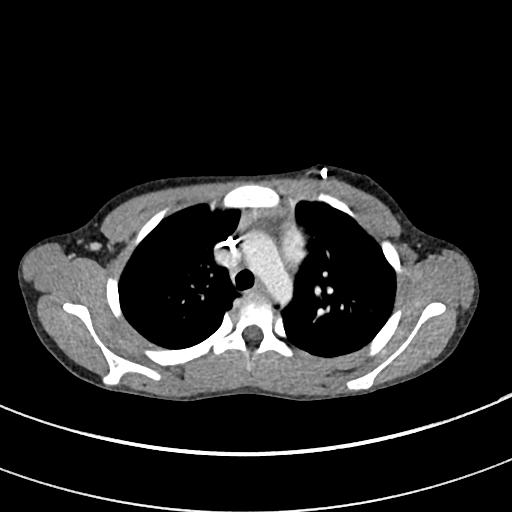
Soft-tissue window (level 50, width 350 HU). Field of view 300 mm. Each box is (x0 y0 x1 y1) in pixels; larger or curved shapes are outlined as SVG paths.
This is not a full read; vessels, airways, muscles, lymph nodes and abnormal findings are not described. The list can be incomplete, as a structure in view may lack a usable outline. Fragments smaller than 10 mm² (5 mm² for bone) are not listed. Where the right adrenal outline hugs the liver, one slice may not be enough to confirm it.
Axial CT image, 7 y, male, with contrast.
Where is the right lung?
Outline M199 204H204L211 212L237 211L239 218L235 228L213 244L211 253L214 263L225 270L234 287L237 274L243 270L251 273L253 283L245 289H236L231 306L223 313L219 326L206 338L187 347H165L145 337L129 322L120 306L118 285L140 243L166 218Z.
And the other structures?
- Spinal canal: (242 325 262 343)
- Left lung: outline M301 202L325 204L354 220L380 248L395 275L393 305L385 322L369 341L347 353L330 356L311 353L295 345L284 328L282 311L294 298L296 278L311 254L309 246L315 237L307 225L298 220L296 210Z with a hole M317 283L323 287L331 285L334 292L330 296L323 292L322 299H318L313 293V286Z with a hole M328 304L330 311L314 321L316 309Z
- Thymus: outline M270 208H283L286 211V213L283 216H269L257 218L241 232L242 218L243 214L246 211Z
- Esophagus: (253 281 265 293)
- Bones: outline M65 303L84 306L90 316L94 333L108 350L118 357L149 368L159 375V379H154L145 374L135 371H126L120 376L116 383H106L104 381V378L110 372L109 364L106 357L84 322L78 316L67 312L63 308V305Z; (107 279 119 315); outline M162 211H164V213L156 225L140 240L136 241L141 229L155 215Z; outline M250 304H254L257 307L263 305L269 307L272 316L271 331L291 352L290 355H284L273 349L258 352L264 334L262 329L255 323L247 325L241 332L245 346L244 350L228 348L216 353L214 346L211 345L205 353L197 357L185 362L166 365L154 361L146 353L147 351L182 350L195 346L207 339L220 327L226 314L232 325L226 334L228 336L235 331L243 309Z; (224 185 277 207); (275 318 284 335); outline M320 195L329 196L343 203L352 214L333 206L323 199H320Z; outline M435 302L443 304L445 306V309L440 314L429 317L420 325L409 343L376 374L369 387H360L355 389L350 388L348 386V382L365 376L390 357L409 337L425 308L429 304Z; outline M398 311L400 312V316L394 332L384 346L379 351L372 354L371 346L373 340L388 320Z; (382 243 399 270)
- Skin surface: outline M315 165L336 166L369 177L394 199L417 227L454 245L471 262L478 283L475 310L456 347L433 369L372 395L330 402L293 401L258 395L162 402L109 393L90 385L61 364L38 337L28 315L18 277L23 256L38 242L79 227L114 196L149 180L173 176L269 174Z